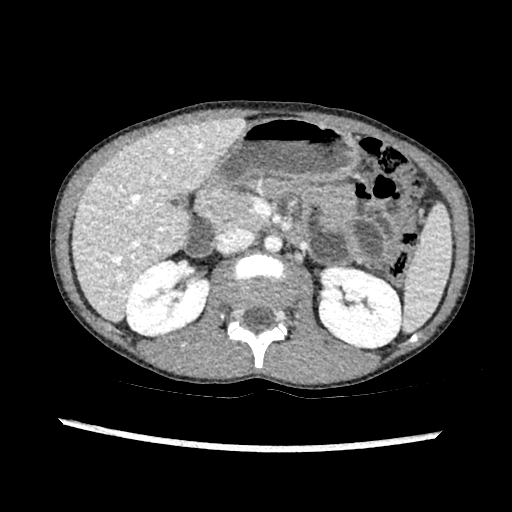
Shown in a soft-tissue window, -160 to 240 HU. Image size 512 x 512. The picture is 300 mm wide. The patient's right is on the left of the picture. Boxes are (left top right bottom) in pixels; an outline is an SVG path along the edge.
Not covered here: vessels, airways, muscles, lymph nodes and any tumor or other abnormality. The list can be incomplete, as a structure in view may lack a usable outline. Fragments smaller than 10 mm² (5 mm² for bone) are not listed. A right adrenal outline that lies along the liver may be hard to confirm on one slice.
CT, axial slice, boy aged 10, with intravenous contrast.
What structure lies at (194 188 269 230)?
Pancreas.
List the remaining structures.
- Liver: outline M227 118L257 121L241 131L199 185L166 198L165 204L170 209L187 213L182 244L141 271L129 289L122 317L107 319L87 298L73 254L74 221L87 185L114 155L140 138L174 126Z; 59.2 cm²
- Gallbladder: (167 196 182 209)
- Spleen: outline M438 202L444 206L450 223L452 249L449 271L441 295L429 317L415 330L404 333L402 322L406 275L428 214Z; 13.9 cm²
- Stomach: outline M285 117L318 122L346 134L357 152L352 170L338 179L258 172L228 186H219L212 181L215 165L250 126Z; 24.1 cm²
- Duodenum: (184 208 217 256); (282 223 304 246); 5.5 cm²
- Small intestine: outline M371 171L397 183L403 194L402 208L407 215L399 229L397 250L386 260L374 263L354 259L347 264L329 265L315 260L306 248L300 198L292 192L270 197L261 190L265 178L303 179L310 184L339 185L349 184Z; 30.0 cm²
- Large intestine: outline M364 136L380 138L403 151L415 166L416 173L425 181L421 199L411 213H408L404 208L405 194L400 183L395 178L376 169L371 160L357 145V140Z; outline M411 216H416L415 227L418 232V238L415 249L403 276L402 283L398 287L388 281L386 278V265L399 250L401 230L408 223V220Z; 11.5 cm²
- Right kidney: outline M166 261L175 262L182 270L181 278L174 286L177 291L182 292L191 283L204 278L209 284L207 296L199 314L188 323L158 335H145L135 331L128 322L126 316L128 298L134 283L142 273Z; 14.6 cm²
- Left kidney: outline M331 267H347L372 274L393 289L400 304V324L396 334L388 342L378 347H361L340 339L324 325L319 314L321 273Z; 18.3 cm²
- Bones: outline M236 321L242 328L248 330L256 337L265 331L277 327L279 324H282L285 327L286 332L284 334V337L282 339L272 340L267 346L264 352L261 367L255 366V358L252 349L247 342L230 339L228 327L232 322Z; (235 254 283 278)
- Skin surface: outline M218 100L299 102L357 112L415 140L451 168L463 184L471 204L475 233L473 266L458 311L431 343L371 379L335 389H295L261 379L200 384L169 379L134 363L102 343L78 321L60 293L50 256L52 212L65 177L92 147L119 130L178 108Z